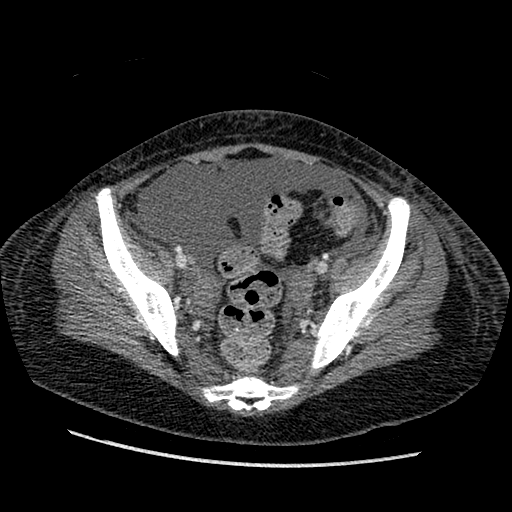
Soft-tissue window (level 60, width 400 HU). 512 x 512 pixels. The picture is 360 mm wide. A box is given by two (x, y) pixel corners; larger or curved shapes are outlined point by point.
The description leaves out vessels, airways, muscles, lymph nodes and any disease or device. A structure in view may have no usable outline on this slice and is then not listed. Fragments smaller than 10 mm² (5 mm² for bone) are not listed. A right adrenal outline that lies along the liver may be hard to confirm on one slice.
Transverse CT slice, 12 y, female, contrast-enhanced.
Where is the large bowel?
Outline (241, 243) (254, 247) (260, 256) (277, 270) (282, 291) (280, 298) (275, 303) (264, 306) (240, 304) (232, 301) (228, 296) (226, 279) (216, 272) (216, 261) (222, 251) (232, 244); outline (273, 193) (282, 194) (287, 197) (292, 196) (299, 202) (299, 215) (287, 232) (287, 250) (281, 258) (276, 260) (268, 258) (260, 248) (261, 210) (265, 199); outline (338, 190) (349, 194) (358, 207) (358, 217) (355, 224) (351, 229) (342, 234) (333, 233) (312, 216) (313, 200) (323, 192); area 32.9 cm².
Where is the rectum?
Outline (226, 304) (265, 308) (273, 314) (274, 326) (266, 337) (271, 346) (271, 353) (261, 369) (251, 372) (241, 371) (230, 366) (223, 359) (220, 346) (224, 335) (218, 328) (217, 318) (221, 308); area 15.7 cm².
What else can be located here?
- Bone: outline (105, 188) (110, 191) (117, 225) (133, 261) (144, 275) (159, 283) (170, 298) (175, 316) (173, 336) (176, 341) (176, 355) (170, 353) (146, 326) (147, 324) (137, 318) (143, 317) (138, 314) (139, 310) (127, 290) (109, 266) (103, 246) (97, 200) (98, 194); outline (245, 377) (261, 380) (265, 384) (277, 388) (295, 386) (297, 389) (289, 397) (284, 399) (272, 399) (270, 404) (265, 409) (261, 410) (253, 405) (254, 403) (263, 400) (263, 396) (246, 397) (236, 395) (234, 397) (237, 400) (250, 406) (249, 409) (243, 407) (237, 410) (228, 404) (229, 400) (226, 398) (210, 401) (204, 395) (206, 393) (204, 391) (205, 389) (210, 389) (215, 386) (224, 386); outline (395, 198) (402, 199) (409, 207) (399, 267) (375, 300) (376, 303) (367, 310) (355, 330) (356, 334) (331, 361) (316, 368) (313, 361) (320, 339) (320, 326) (334, 300) (358, 288) (379, 263) (390, 236) (391, 214) (388, 206)
- Body surface (skin): outline (241, 109) (300, 114) (357, 138) (429, 187) (495, 257) (510, 283) (510, 295) (495, 344) (480, 377) (456, 401) (425, 417) (380, 427) (354, 437) (300, 447) (263, 447) (187, 439) (133, 425) (55, 395) (34, 381) (16, 344) (1, 296) (1, 243) (88, 174) (123, 152) (192, 118)